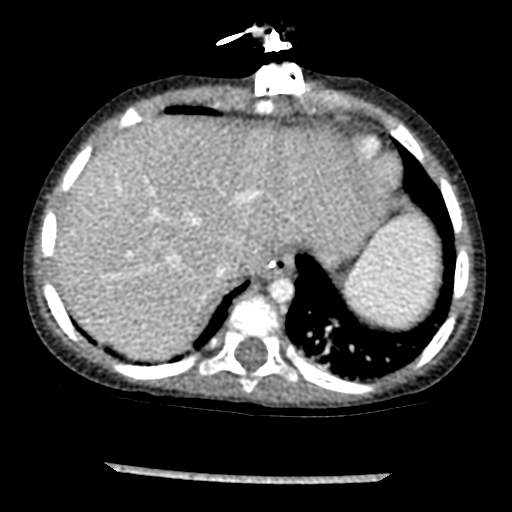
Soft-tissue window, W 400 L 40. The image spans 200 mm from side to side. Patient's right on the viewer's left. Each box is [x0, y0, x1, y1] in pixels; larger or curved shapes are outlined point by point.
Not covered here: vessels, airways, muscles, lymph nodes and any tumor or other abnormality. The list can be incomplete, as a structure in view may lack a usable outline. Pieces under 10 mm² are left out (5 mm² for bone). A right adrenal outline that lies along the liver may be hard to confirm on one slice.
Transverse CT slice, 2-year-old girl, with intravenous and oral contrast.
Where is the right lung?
At [169, 106, 210, 113]; outline 229,294 233,295 227,307 223,321 215,332 202,345 197,345 197,340 210,323 212,317 219,306; 1.2 cm².
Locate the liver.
Outline 172,115 265,119 333,128 349,140 367,191 384,208 384,214 356,254 331,269 302,246 280,249 258,259 226,282 195,337 184,350 164,360 146,361 111,348 76,321 58,289 54,244 64,200 96,155 134,124; 81.1 cm².
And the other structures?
- Spinal canal: outline 249,337 257,338 266,347 268,352 268,357 266,361 256,367 247,367 241,365 235,360 233,355 234,348 243,340
- Esophagus: [262, 254, 293, 277]
- Left lung: outline 299,256 306,256 317,264 351,317 345,321 333,314 328,315 320,335 315,334 314,327 308,329 305,332 305,337 312,341 314,348 312,351 307,350 303,343 294,342 286,329 286,318 296,297 296,280 300,274 296,259; outline 400,147 419,163 445,205 455,255 451,297 445,317 427,326 431,337 410,360 397,367 351,376 337,370 329,359 335,351 342,351 341,343 346,347 345,352 354,356 358,347 353,338 362,331 394,336 416,330 437,309 444,286 444,240 432,217 404,187 404,161; 13.3 cm²
- Spleen: outline 417,209 427,217 439,244 440,265 435,289 427,309 415,323 403,329 382,327 353,310 344,295 343,286 373,236 386,224; 12.5 cm²
- Heart: outline 367,133 373,133 392,145 402,163 402,179 400,184 393,192 382,197 377,196 370,189 358,150 354,143 356,136; 3.3 cm²
- Bones: [41, 212, 56, 255]; [45, 285, 76, 339]; [62, 147, 90, 189]; outline 189,359 191,359 193,363 186,370 174,375 153,379 135,378 119,371 116,368 116,366 118,365 141,367 158,366 162,364 178,363; [121, 108, 141, 125]; outline 260,298 268,306 268,309 274,313 277,323 265,334 268,337 277,339 279,357 295,373 297,378 294,381 290,380 286,376 286,371 266,375 257,374 258,369 267,361 268,350 263,339 252,334 246,334 234,349 233,357 243,369 242,373 228,369 220,369 213,373 201,373 200,366 202,363 211,360 213,363 219,364 226,360 227,352 215,360 213,358 224,348 228,332 242,333 231,319 236,306 242,302 250,302; [257, 101, 272, 112]; outline 290,346 299,358 301,358 305,362 323,372 343,381 367,386 369,389 360,393 347,393 331,390 307,380 294,363 294,361 288,355 287,349; [391, 125, 422, 159]; outline 450,318 453,319 453,324 447,338 441,347 428,361 419,365 420,361 424,356 426,348 441,327; [441, 180, 461, 231]; [454, 252, 468, 296]
- Skin surface: outline 279,60 319,72 359,78 380,86 420,114 449,148 473,199 485,248 485,297 469,348 444,377 426,389 389,401 343,409 272,409 156,397 99,385 75,373 50,352 36,332 28,311 22,277 28,222 54,161 74,133 101,106 129,88 187,74 238,76